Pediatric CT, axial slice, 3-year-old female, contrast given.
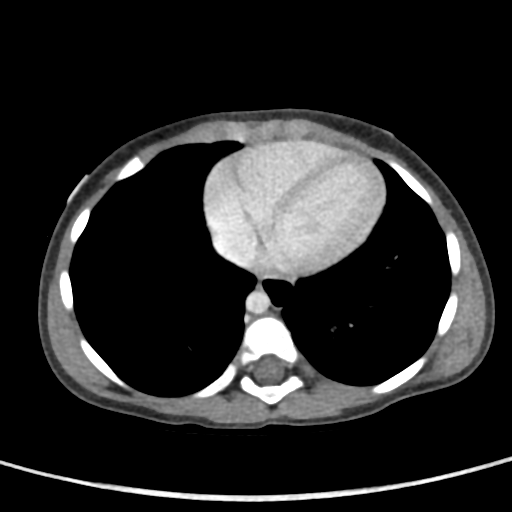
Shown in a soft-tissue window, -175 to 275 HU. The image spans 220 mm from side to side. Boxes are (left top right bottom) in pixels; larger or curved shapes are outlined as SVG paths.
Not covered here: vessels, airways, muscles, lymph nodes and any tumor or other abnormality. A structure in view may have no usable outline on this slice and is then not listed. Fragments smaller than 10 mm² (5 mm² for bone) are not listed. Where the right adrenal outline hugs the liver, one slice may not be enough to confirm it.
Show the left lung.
Outline M379 162L386 164L431 210L445 238L449 293L433 337L418 358L378 383L355 385L325 375L309 361L285 321L284 306L273 303L264 283L266 280H281L294 288L299 280L327 273L346 262L369 240L388 203V187Z.
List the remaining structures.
Vertebral canal: (254 356 283 383)
Right lung: outline M217 142H234L237 146L221 155L207 171L201 186V212L213 254L224 264L244 270L255 279L243 300L241 340L224 370L202 388L184 395L147 393L127 383L86 338L74 308L70 278L74 249L93 210L116 184L137 174L167 150Z
Heart: outline M282 140L318 142L358 154L375 167L384 186L380 212L361 242L328 266L297 276L261 273L231 259L216 243L204 208L208 178L217 163L249 146Z
Esophagus: (260 277 294 308)
Bone: (60 272 72 308); (71 209 89 241); outline M83 340L103 360L122 384L111 379L91 362L82 348L81 342Z; (118 158 143 178); outline M231 365L234 367V374L226 385L211 395H197L221 377Z; outline M293 376L296 377L302 384L299 387L288 392L274 403H268L258 396L246 391L242 387L241 383L242 379L247 377L258 387L280 386Z; (242 317 296 362); outline M421 359H423L421 367L409 379L389 391L379 393L374 391V389L377 386Z; outline M391 162L397 164L407 171L428 193L431 202L427 201L418 194L391 165Z; (439 295 457 334); (447 233 460 273)
Body surface (skin): outline M270 108L321 110L373 124L403 142L439 177L475 234L493 289L495 322L491 342L482 360L472 372L452 385L403 399L358 419L327 425L263 429L174 425L119 413L81 399L50 366L39 329V288L44 261L71 194L83 178L115 150L147 132L204 114Z